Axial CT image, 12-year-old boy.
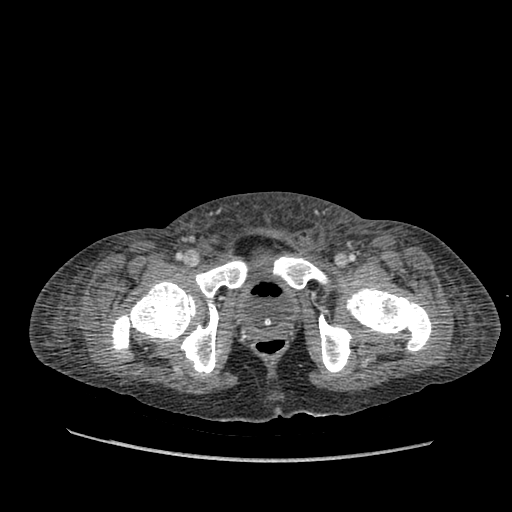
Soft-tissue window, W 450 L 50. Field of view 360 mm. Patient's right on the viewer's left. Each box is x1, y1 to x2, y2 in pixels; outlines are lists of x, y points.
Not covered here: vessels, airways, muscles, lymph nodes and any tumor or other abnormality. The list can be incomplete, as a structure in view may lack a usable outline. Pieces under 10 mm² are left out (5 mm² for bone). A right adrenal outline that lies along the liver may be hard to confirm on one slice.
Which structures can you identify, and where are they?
| Organ or tissue | Where |
|---|---|
| Right proximal femur | outline [162, 281, 173, 282, 193, 298, 195, 313, 189, 319, 183, 332, 172, 339, 163, 339, 130, 326, 127, 349, 116, 349, 112, 338, 112, 329, 116, 320, 128, 314, 156, 284] |
| Urinary bladder | outline [260, 250, 268, 250, 274, 255, 271, 273, 291, 290, 297, 301, 297, 316, 288, 325, 265, 328, 251, 327, 244, 324, 238, 316, 238, 301, 250, 274, 251, 261, 254, 254] |
| Rectum | outline [268, 337, 286, 337, 290, 341, 289, 347, 277, 363, 276, 378, 268, 377, 266, 365, 250, 349, 250, 345, 252, 342, 257, 339] |
| Left proximal femur | outline [365, 289, 403, 297, 424, 310, 431, 330, 418, 350, 411, 351, 408, 348, 408, 343, 412, 337, 408, 327, 396, 333, 379, 331, 365, 325, 350, 312, 348, 306, 350, 297, 355, 292] |
| Other bones | outline [209, 303, 215, 307, 218, 314, 218, 319, 215, 335, 216, 361, 213, 369, 206, 373, 204, 371, 199, 372, 194, 368, 194, 363, 186, 356, 185, 351, 181, 348, 181, 345, 198, 325, 203, 329, 207, 327, 210, 318]; outline [232, 261, 240, 261, 246, 267, 244, 280, 238, 287, 235, 288, 230, 288, 223, 284, 217, 288, 212, 297, 208, 297, 201, 290, 197, 283, 196, 276, 198, 274, 205, 273, 216, 267, 222, 266]; x1=273 y1=257 x2=325 y2=288; x1=318 y1=315 x2=351 y2=372 |
| Skin surface | outline [252, 192, 292, 192, 313, 196, 365, 218, 404, 222, 437, 237, 472, 271, 495, 306, 499, 332, 489, 357, 456, 379, 434, 383, 355, 413, 304, 413, 260, 422, 211, 421, 158, 409, 127, 395, 81, 383, 52, 369, 37, 357, 30, 343, 30, 318, 34, 304, 52, 275, 74, 255, 108, 236, 129, 230, 159, 228, 211, 200] |